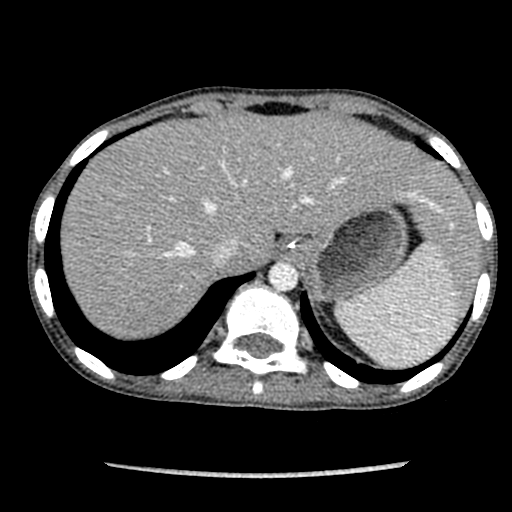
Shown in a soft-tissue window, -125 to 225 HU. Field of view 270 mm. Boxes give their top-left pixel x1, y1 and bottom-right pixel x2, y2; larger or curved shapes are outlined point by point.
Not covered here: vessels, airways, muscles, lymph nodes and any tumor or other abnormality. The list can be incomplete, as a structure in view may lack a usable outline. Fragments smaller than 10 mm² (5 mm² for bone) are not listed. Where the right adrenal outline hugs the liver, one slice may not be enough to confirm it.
CT, axial slice, male aged 12, IV contrast given.
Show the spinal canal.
At x1=247 y1=334 x2=274 y2=356.
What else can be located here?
Right lung: outline [81, 164, 59, 217, 59, 261, 67, 291, 83, 319, 98, 332, 118, 342, 145, 342, 158, 338, 183, 322, 217, 282, 251, 276, 232, 291, 201, 342, 184, 359, 166, 369, 153, 373, 127, 373, 107, 365, 76, 344, 56, 312, 46, 270, 46, 237, 56, 199, 72, 171]
Left lung: outline [303, 295, 306, 296, 313, 318, 327, 341, 336, 350, 350, 358, 357, 365, 362, 364, 374, 370, 387, 370, 392, 372, 409, 370, 424, 365, 436, 357, 436, 359, 415, 374, 401, 381, 380, 383, 378, 381, 363, 381, 358, 379, 328, 360, 318, 348, 302, 317, 300, 300]
Esophagus: x1=278 y1=236 x2=306 y2=256
Liver: outline [314, 111, 340, 112, 362, 120, 417, 146, 456, 176, 471, 203, 480, 238, 475, 284, 464, 316, 459, 314, 456, 283, 441, 245, 419, 232, 406, 207, 371, 202, 348, 209, 314, 233, 278, 231, 273, 236, 270, 256, 263, 264, 215, 280, 178, 322, 158, 334, 122, 338, 104, 331, 87, 318, 66, 278, 60, 234, 70, 193, 96, 154, 114, 142, 159, 122, 223, 112, 285, 115]
Spleen: outline [424, 241, 430, 241, 439, 248, 450, 270, 457, 300, 455, 325, 446, 343, 429, 358, 407, 367, 385, 366, 353, 342, 336, 319, 334, 306, 385, 279]
Stomach: outline [371, 205, 388, 206, 402, 216, 407, 233, 403, 256, 388, 274, 365, 289, 334, 301, 324, 300, 316, 291, 308, 270, 310, 256, 320, 238, 336, 221, 354, 210]
Left adrenal gland: x1=315 y1=299 x2=330 y2=322
Bones: x1=34 y1=269 x2=52 y2=315; x1=35 y1=197 x2=53 y2=241; outline [101, 131, 107, 132, 104, 139, 85, 157, 76, 163, 71, 164, 70, 161, 75, 152, 88, 139]; outline [76, 348, 98, 359, 111, 372, 112, 377, 104, 377, 84, 364, 76, 355]; outline [192, 356, 196, 358, 194, 365, 181, 377, 175, 379, 166, 379, 162, 376, 165, 372]; outline [253, 288, 262, 288, 280, 296, 291, 308, 298, 328, 294, 345, 295, 355, 304, 365, 302, 371, 273, 370, 256, 373, 236, 363, 219, 361, 214, 356, 228, 336, 227, 317, 232, 304, 242, 292] with a hole [255, 331, 264, 331, 278, 339, 285, 345, 284, 350, 264, 359, 257, 359, 245, 351, 232, 348, 230, 343, 235, 337]; x1=253 y1=382 x2=261 y2=392; outline [326, 362, 333, 365, 356, 380, 358, 383, 357, 385, 352, 388, 347, 388, 336, 383, 329, 376, 324, 367, 324, 364]; outline [438, 363, 442, 365, 441, 369, 432, 379, 414, 389, 408, 391, 402, 390, 404, 384, 417, 374, 430, 366]; outline [435, 137, 443, 141, 455, 154, 459, 162, 458, 167, 452, 165, 433, 147, 430, 141, 432, 138]; x1=473 y1=274 x2=489 y2=319; x1=476 y1=202 x2=492 y2=239
Skin surface: outline [207, 86, 344, 88, 367, 92, 424, 121, 460, 154, 493, 213, 497, 234, 497, 278, 491, 307, 477, 337, 462, 362, 442, 384, 420, 399, 384, 409, 277, 411, 158, 401, 125, 395, 83, 377, 61, 356, 37, 315, 28, 282, 30, 222, 41, 192, 76, 146, 103, 124, 161, 98]